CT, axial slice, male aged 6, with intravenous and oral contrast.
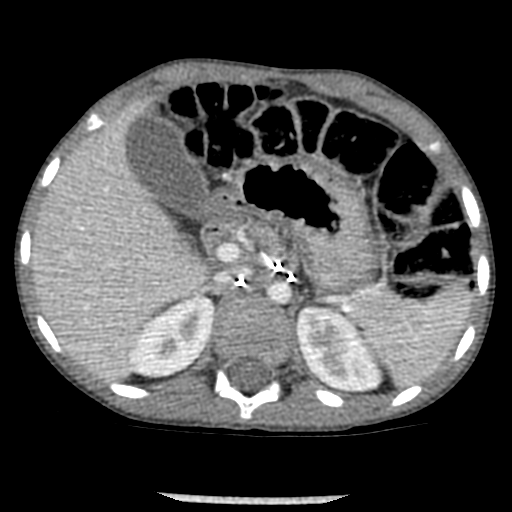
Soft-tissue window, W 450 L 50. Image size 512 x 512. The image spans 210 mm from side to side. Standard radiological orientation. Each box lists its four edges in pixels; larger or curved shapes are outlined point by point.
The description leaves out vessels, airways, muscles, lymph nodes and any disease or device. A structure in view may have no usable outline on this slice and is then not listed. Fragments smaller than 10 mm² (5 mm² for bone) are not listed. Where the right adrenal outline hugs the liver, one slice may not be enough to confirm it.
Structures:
Spinal canal: left=230, top=356, right=268, bottom=390
Liver: outline (152, 98) (157, 101) (155, 107) (133, 114) (121, 132) (121, 164) (132, 184) (167, 217) (207, 269) (194, 289) (158, 307) (143, 322) (127, 353) (129, 373) (122, 379) (106, 379) (76, 359) (51, 328) (36, 287) (34, 235) (42, 204) (77, 149) (117, 114) (137, 102)
Gallbladder: outline (139, 114) (164, 118) (177, 128) (185, 150) (209, 188) (212, 206) (204, 217) (190, 216) (155, 199) (132, 179) (124, 162) (122, 139) (129, 121)
Spleen: outline (457, 282) (462, 282) (469, 290) (469, 308) (455, 344) (425, 377) (405, 387) (396, 386) (371, 346) (366, 336) (367, 329) (373, 324) (420, 308)
Stomach: outline (286, 159) (307, 159) (323, 164) (347, 179) (361, 194) (377, 249) (375, 269) (366, 281) (344, 288) (320, 285) (314, 278) (300, 241) (276, 223) (250, 213) (241, 203) (236, 177) (244, 165)
Pancreas: left=347, top=287, right=410, bottom=326
Duodenum: outline (218, 187) (227, 187) (233, 192) (238, 203) (244, 211) (244, 218) (220, 241) (216, 244) (208, 245) (200, 236) (200, 228) (203, 224) (210, 220) (214, 214) (215, 203) (212, 192)
Large intestine: outline (198, 80) (280, 84) (292, 95) (316, 95) (334, 106) (370, 114) (402, 131) (428, 157) (465, 210) (474, 246) (474, 282) (464, 279) (450, 281) (434, 297) (422, 301) (406, 299) (388, 288) (373, 217) (375, 183) (371, 178) (354, 177) (326, 161) (307, 155) (248, 159) (223, 174) (207, 169) (194, 157) (178, 122) (164, 111) (161, 104) (161, 97) (167, 89)
Right adrenal gland: left=201, top=281, right=224, bottom=294
Left adrenal gland: left=295, top=290, right=309, bottom=308
Right kidney: outline (200, 296) (211, 300) (213, 319) (207, 342) (199, 355) (183, 369) (168, 375) (146, 376) (133, 371) (129, 365) (129, 354) (142, 328) (166, 309)
Left kidney: outline (306, 306) (328, 308) (354, 325) (381, 370) (382, 379) (376, 387) (366, 391) (338, 389) (326, 384) (311, 370) (302, 355) (296, 333) (298, 315)
Bones: left=20, top=231, right=30, bottom=263; left=37, top=316, right=60, bottom=351; left=41, top=158, right=59, bottom=185; left=88, top=114, right=103, bottom=129; left=111, top=383, right=147, bottom=398; outline (220, 371) (227, 379) (229, 385) (246, 398) (251, 398) (256, 394) (268, 389) (274, 383) (278, 386) (277, 398) (274, 401) (267, 401) (260, 404) (252, 410) (248, 418) (244, 418) (240, 414) (241, 409) (238, 403) (231, 398) (221, 396) (219, 392) (216, 390) (218, 373); left=316, top=390, right=342, bottom=406; left=392, top=385, right=420, bottom=405; left=430, top=143, right=438, bottom=149; left=454, top=326, right=474, bottom=359; left=462, top=187, right=479, bottom=226; left=477, top=256, right=489, bottom=294
Skin surface: outline (188, 58) (358, 72) (381, 82) (415, 104) (448, 139) (468, 170) (483, 203) (493, 248) (495, 286) (489, 324) (476, 357) (455, 385) (437, 400) (400, 419) (313, 437) (157, 425) (124, 417) (104, 407) (67, 380) (40, 350) (22, 314) (14, 271) (18, 222) (38, 171) (58, 141) (101, 97) (145, 70)